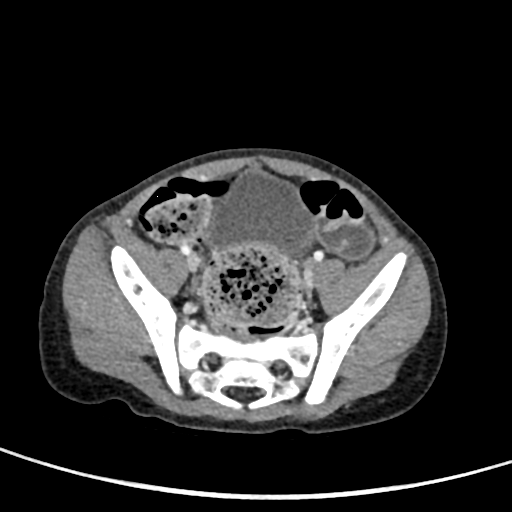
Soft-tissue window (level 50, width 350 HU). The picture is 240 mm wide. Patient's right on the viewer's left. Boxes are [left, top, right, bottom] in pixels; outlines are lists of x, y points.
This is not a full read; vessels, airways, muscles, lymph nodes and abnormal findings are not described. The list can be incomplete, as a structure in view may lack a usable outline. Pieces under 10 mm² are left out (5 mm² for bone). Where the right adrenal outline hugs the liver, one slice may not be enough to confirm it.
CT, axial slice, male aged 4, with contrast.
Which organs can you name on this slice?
Small intestine, large intestine, urinary bladder and rectum.
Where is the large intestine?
Outline 174,176 200,180 222,179 229,182 228,190 214,203 205,225 204,237 198,244 161,243 147,235 138,221 141,204 155,189.
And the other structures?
Small intestine: outline 297,178 334,180 348,188 358,198 375,234 374,247 367,256 359,260 349,260 311,242 313,219 298,193 294,181
Urinary bladder: outline 249,169 259,170 294,188 311,218 311,235 300,251 289,252 265,243 213,247 207,242 207,225 217,205 240,175
Rectum: outline 249,245 267,246 286,255 295,264 301,280 301,300 293,322 271,336 239,337 224,333 212,324 204,309 202,280 211,259 224,250
Skeleton: outline 116,246 126,251 146,279 169,302 175,314 173,341 178,365 179,392 177,393 166,379 142,319 118,285 111,261 112,250; outline 185,325 240,344 312,333 317,344 316,354 308,374 300,379 298,391 273,403 255,408 249,406 267,393 255,384 222,386 220,393 238,403 240,406 236,408 193,388 189,380 194,372 215,373 235,358 207,351 198,359 195,368 184,367 180,362 178,343 179,333 with a hole 278,358 291,367 292,376 288,380 284,374 275,376 269,370 270,363; outline 400,252 405,255 405,261 390,296 355,335 323,400 319,403 308,403 305,399 319,361 325,325 345,311
Outer skin contour: outline 231,148 278,148 321,158 375,192 426,244 435,260 445,294 448,335 439,372 426,395 411,410 381,423 331,436 291,432 234,434 177,427 141,416 116,403 80,403 64,397 48,383 39,360 38,313 48,269 70,229 94,207 129,188 195,156